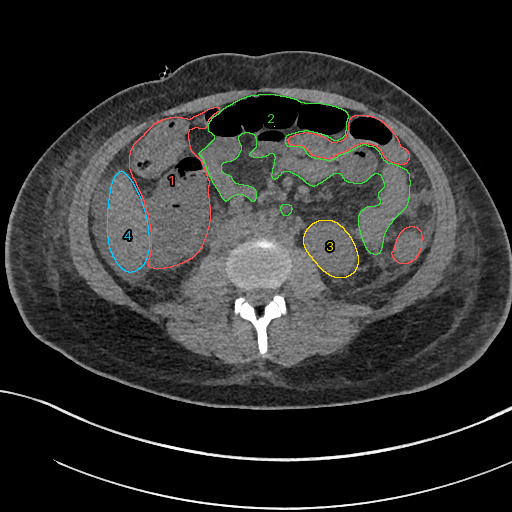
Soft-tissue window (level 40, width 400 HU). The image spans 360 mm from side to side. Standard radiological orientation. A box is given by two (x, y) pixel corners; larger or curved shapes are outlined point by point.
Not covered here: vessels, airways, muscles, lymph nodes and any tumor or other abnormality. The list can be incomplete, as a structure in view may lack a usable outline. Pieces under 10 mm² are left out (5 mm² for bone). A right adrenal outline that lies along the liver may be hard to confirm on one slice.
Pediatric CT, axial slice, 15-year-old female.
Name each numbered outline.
1: large intestine
2: small intestine
3: left kidney
4: liver
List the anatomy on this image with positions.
| Organ or tissue | Where |
|---|---|
| Liver | outline (121, 170) (131, 179) (141, 198) (149, 234) (147, 258) (140, 268) (131, 272) (125, 271) (117, 264) (110, 251) (107, 237) (107, 208) (110, 187) (114, 176) |
| Large intestine | outline (213, 107) (218, 107) (219, 111) (208, 120) (207, 126) (195, 127) (188, 132) (190, 148) (201, 160) (209, 180) (210, 221) (207, 234) (199, 251) (187, 261) (164, 268) (149, 267) (150, 225) (144, 201) (129, 169) (130, 150) (154, 123) (170, 117) (189, 119); outline (354, 115) (368, 115) (384, 122) (395, 134) (400, 145) (408, 151) (409, 159) (407, 162) (404, 164) (391, 162) (383, 156) (375, 145) (367, 143) (355, 145) (330, 158) (312, 155) (302, 145) (288, 143) (287, 139) (290, 136) (303, 132) (318, 134) (332, 142) (340, 141) (346, 136) (349, 119); outline (409, 226) (417, 227) (421, 231) (421, 248) (415, 259) (408, 263) (399, 263) (392, 257) (391, 252) (394, 248) (399, 233) (404, 228) |
| Small intestine | outline (258, 94) (329, 104) (347, 112) (342, 138) (333, 140) (305, 130) (287, 135) (285, 142) (288, 146) (300, 146) (312, 157) (330, 160) (366, 144) (375, 147) (388, 163) (407, 170) (410, 180) (407, 205) (387, 228) (379, 253) (373, 254) (366, 249) (358, 226) (360, 211) (380, 202) (378, 192) (384, 183) (377, 173) (362, 183) (348, 182) (339, 173) (334, 173) (314, 186) (289, 171) (274, 179) (271, 176) (274, 155) (249, 155) (256, 146) (256, 138) (245, 132) (238, 137) (241, 145) (238, 156) (224, 162) (221, 170) (236, 183) (253, 187) (256, 198) (251, 201) (242, 194) (236, 194) (225, 201) (221, 197) (198, 154) (214, 138) (208, 131) (208, 123) (226, 106); (280, 204)-(292, 215) |
| Left kidney | outline (318, 220) (332, 220) (337, 222) (351, 237) (357, 251) (358, 264) (355, 271) (350, 275) (346, 277) (329, 275) (317, 265) (306, 251) (303, 244) (304, 233) (312, 223) |
| Skeleton | outline (257, 240) (267, 240) (281, 246) (290, 257) (288, 276) (275, 288) (255, 287) (249, 290) (237, 286) (228, 277) (226, 263) (230, 251) (239, 244); outline (275, 296) (280, 296) (283, 298) (285, 304) (285, 311) (281, 313) (279, 316) (272, 318) (266, 325) (265, 329) (267, 337) (267, 347) (265, 352) (261, 353) (258, 346) (258, 334) (255, 326) (248, 319) (242, 317) (239, 312) (236, 312) (235, 302) (236, 300) (242, 298) (253, 308) (255, 318) (257, 320) (264, 316) (266, 306) (273, 300) |
| Outer skin contour | outline (286, 50) (336, 56) (386, 78) (426, 108) (473, 165) (510, 236) (511, 246) (510, 316) (483, 354) (446, 381) (414, 393) (331, 407) (237, 409) (183, 403) (125, 385) (89, 371) (41, 341) (26, 326) (14, 302) (1, 259) (16, 197) (40, 157) (87, 112) (131, 86) (161, 82) (186, 63) (210, 54) (231, 52) (257, 56) |